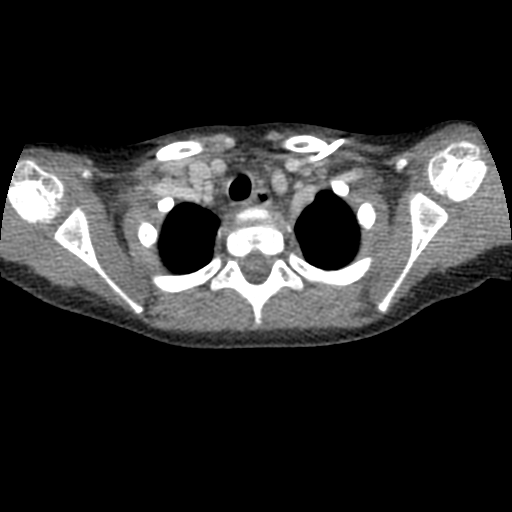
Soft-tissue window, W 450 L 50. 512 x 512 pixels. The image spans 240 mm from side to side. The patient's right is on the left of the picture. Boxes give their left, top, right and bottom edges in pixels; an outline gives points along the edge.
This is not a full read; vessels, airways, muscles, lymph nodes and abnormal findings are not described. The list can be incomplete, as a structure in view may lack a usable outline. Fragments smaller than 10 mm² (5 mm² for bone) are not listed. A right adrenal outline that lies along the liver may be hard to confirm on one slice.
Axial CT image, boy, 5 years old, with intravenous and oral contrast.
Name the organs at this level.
Spinal canal, right lung, left lung and esophagus.
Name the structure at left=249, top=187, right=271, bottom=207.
Esophagus.
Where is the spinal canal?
At left=243, top=253, right=268, bottom=284.
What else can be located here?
- Right lung: outline (182, 204) (198, 206) (207, 210) (217, 219) (209, 260) (201, 267) (187, 272) (171, 267) (164, 259) (161, 249) (162, 232) (166, 220) (170, 213); about 6.6 cm² on this slice
- Left lung: outline (322, 190) (332, 192) (350, 208) (359, 228) (359, 244) (355, 255) (345, 265) (336, 269) (323, 269) (308, 262) (302, 253) (294, 230) (303, 210); about 8.4 cm² on this slice
- Skeleton: left=9, top=161, right=63, bottom=222; outline (77, 208) (85, 216) (90, 241) (95, 258) (100, 268) (131, 301) (142, 309) (141, 311) (137, 312) (93, 267) (55, 239) (55, 233) (58, 228); left=82, top=170, right=91, bottom=178; left=138, top=222, right=157, bottom=247; outline (216, 258) (219, 259) (220, 266) (215, 273) (204, 282) (189, 287) (187, 289) (170, 292) (160, 288) (154, 281) (154, 278) (156, 276) (184, 276) (187, 274) (191, 274) (200, 270); left=156, top=141, right=201, bottom=161; left=157, top=196, right=173, bottom=212; outline (230, 260) (236, 262) (244, 279) (253, 285) (262, 284) (270, 275) (274, 263) (277, 260) (282, 260) (301, 280) (302, 286) (298, 289) (290, 286) (282, 286) (264, 302) (260, 310) (259, 322) (257, 322) (253, 306) (237, 290) (232, 287) (217, 289) (211, 287) (212, 281); left=227, top=225, right=283, bottom=256; left=238, top=208, right=267, bottom=220; left=285, top=135, right=325, bottom=152; outline (291, 254) (324, 272) (341, 270) (364, 258) (370, 258) (371, 260) (368, 268) (358, 279) (349, 284) (336, 285) (325, 283) (322, 281) (312, 281) (303, 276) (290, 264) (289, 259); left=331, top=179, right=348, bottom=195; left=357, top=202, right=375, bottom=228; outline (418, 193) (421, 193) (442, 208) (447, 214) (447, 219) (412, 262) (391, 296) (386, 308) (382, 311) (378, 306) (402, 274) (410, 257) (412, 243) (410, 201); left=397, top=160, right=406, bottom=169; left=428, top=142, right=486, bottom=201
- Outer skin contour: outline (449, 120) (470, 124) (482, 138) (494, 164) (510, 207) (510, 278) (485, 283) (436, 303) (376, 335) (310, 347) (183, 347) (58, 308) (1, 279) (1, 207) (21, 156) (35, 144) (127, 144) (196, 126) (268, 122) (305, 123) (361, 133) (393, 133)